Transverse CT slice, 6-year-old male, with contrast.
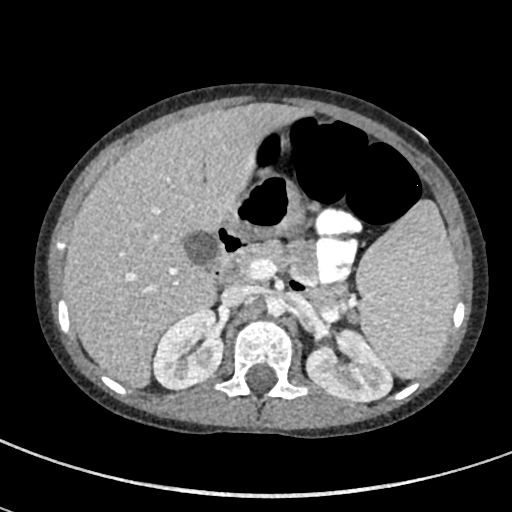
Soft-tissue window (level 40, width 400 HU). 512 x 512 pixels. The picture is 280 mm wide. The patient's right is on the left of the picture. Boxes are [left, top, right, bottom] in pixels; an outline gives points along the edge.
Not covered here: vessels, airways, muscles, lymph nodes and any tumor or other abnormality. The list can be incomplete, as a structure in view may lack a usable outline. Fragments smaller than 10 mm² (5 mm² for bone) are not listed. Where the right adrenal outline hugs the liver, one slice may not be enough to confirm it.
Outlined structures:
Liver at outline 260,102 306,107 313,111 267,131 255,146 251,177 228,213 212,232 195,227 182,237 181,244 189,261 211,279 215,300 210,306 188,313 168,326 153,348 148,383 141,388 127,386 110,376 87,352 68,307 64,287 65,261 77,214 103,173 145,139 193,118. Right kidney at outline 204,310 210,310 215,315 209,335 213,339 220,339 222,343 221,360 218,366 208,377 185,388 173,389 164,386 154,373 154,358 161,338 182,318. The gallbladder is at outline 193,230 201,230 209,234 215,240 217,246 217,252 215,257 210,262 204,265 198,265 193,262 184,247 184,238. The duodenum is at outline 219,253 221,253 225,258 225,261 221,269 221,276 223,280 223,287 221,289 218,289 216,287 212,277 205,267 212,263. Stomach at outline 271,173 286,176 296,186 304,212 299,227 287,237 256,241 225,255 216,241 216,227 230,213 238,198 249,186. Pancreas: outline 269,240 279,240 281,242 288,262 287,270 285,272 280,272 276,264 271,259 260,256 250,261 247,265 250,276 249,281 233,282 228,281 223,277 224,266 227,260 234,253 248,246; outline 338,282 342,282 349,291 349,297 340,304 331,308 324,308 317,305 311,299 310,296 313,289 321,286 335,284. The vertebral canal is at outline 257,364 262,364 271,367 274,370 277,379 276,382 267,391 263,393 258,393 251,389 245,379 248,370 252,366. Large bowel: outline 272,130 277,131 281,136 281,153 274,164 266,168 261,168 258,166 256,162 255,151 260,140 268,132; outline 307,115 313,115 321,122 341,119 360,128 367,135 368,146 378,141 392,146 417,173 421,182 420,197 386,225 373,225 361,220 349,207 345,195 332,205 308,198 295,179 288,139 290,125. Small bowel at outline 329,207 338,207 351,213 362,225 362,231 352,235 357,244 349,274 344,280 313,287 308,296 289,291 284,283 284,277 290,267 286,246 303,234 318,215. Left kidney: outline 344,329 356,331 390,373 392,385 385,395 371,401 344,399 330,393 309,377 306,363 316,349 325,351 336,364 344,365 351,362 337,343 337,335. The spleen is at outline 422,199 432,200 439,211 455,265 457,293 440,353 418,377 402,378 383,361 362,331 360,292 355,274 360,260 372,244. Bone: [59, 301, 69, 331]; [102, 377, 125, 393]; outline 256,322 272,323 288,337 291,353 286,379 296,388 305,388 306,393 290,399 268,395 277,383 278,377 276,370 262,360 249,366 244,374 248,393 229,395 216,388 217,384 228,382 233,378 238,335; [396, 384, 418, 399]; [453, 303, 463, 326]. Body surface (skin) at outline 234,83 313,86 370,102 419,131 446,162 467,194 481,229 487,259 487,307 483,326 473,352 456,378 434,400 408,417 364,433 318,439 257,433 175,433 130,421 97,403 67,375 48,346 36,309 34,259 44,216 64,178 95,142 136,112 182,92.